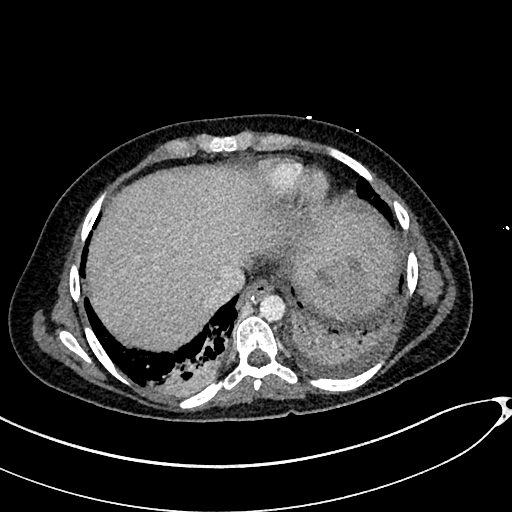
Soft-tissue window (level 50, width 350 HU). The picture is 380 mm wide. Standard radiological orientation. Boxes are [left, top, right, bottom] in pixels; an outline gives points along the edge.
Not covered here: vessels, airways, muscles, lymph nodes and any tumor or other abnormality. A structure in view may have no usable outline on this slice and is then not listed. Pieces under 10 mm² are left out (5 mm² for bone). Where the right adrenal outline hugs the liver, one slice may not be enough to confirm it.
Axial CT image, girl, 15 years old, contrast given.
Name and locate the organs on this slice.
| Label | Position |
|---|---|
| Spinal canal | outline 256,349 261,349 266,353 267,361 264,365 253,366 249,363 249,354 |
| Right lung | outline 91,312 97,317 107,332 127,350 135,349 156,354 164,352 173,354 188,344 206,327 209,332 205,335 200,349 192,357 186,357 181,361 175,362 171,369 159,379 148,379 143,384 140,384 133,380 110,357 92,328 88,318; outline 232,301 234,303 233,306 236,312 236,315 232,322 232,326 228,326 220,331 216,331 218,326 213,325 210,322 210,320 220,308 |
| Left lung | outline 360,179 363,179 371,187 373,192 386,204 390,212 389,218 372,203 371,201 374,198 373,196 366,199 358,194 356,187 |
| Heart | outline 278,153 310,158 329,171 334,181 333,190 321,207 309,212 295,211 265,194 250,181 245,170 247,162 260,155 |
| Esophagus | outline 264,278 270,279 274,282 276,287 275,290 254,303 248,302 244,296 245,287 255,280 |
| Liver | outline 219,163 236,165 258,192 282,207 289,223 285,240 277,251 245,268 242,288 222,304 189,341 172,352 129,348 107,328 88,297 85,272 94,230 116,196 136,180 173,167; outline 332,205 358,206 371,213 383,225 389,237 391,256 387,283 369,262 355,254 327,259 295,279 292,255 296,239 305,223 317,211 |
| Spleen | outline 346,256 365,262 379,277 386,292 385,303 378,312 354,322 339,322 323,316 310,307 297,292 298,284 313,270 |
| Bones | outline 61,332 68,332 72,335 78,345 89,358 90,360 88,362 71,350 61,340; outline 73,266 75,266 77,270 79,280 79,295 76,300 72,297 69,287 69,276; outline 102,196 103,197 101,200 99,211 87,235 84,239 82,239 82,226 86,216; outline 86,328 91,330 111,361 114,369 126,381 126,383 113,375 98,359 87,340 85,331; outline 253,316 262,320 270,329 276,346 276,353 273,358 281,366 289,369 295,375 296,381 291,383 277,374 269,373 258,379 261,383 255,389 253,383 257,378 246,375 229,389 222,385 207,401 189,408 182,407 180,405 182,402 198,394 209,385 223,383 238,367 240,353 236,346 237,338 235,333 244,320 with a hole 256,340 260,344 259,346 272,359 269,364 260,368 250,366 246,362 248,354 255,347; outline 225,138 231,138 235,141 234,149 226,150 222,148 219,151 217,151 214,150 212,146 210,146 214,139 222,140; outline 378,364 380,365 379,367 368,379 360,385 349,390 326,390 312,383 312,381 320,379 339,380 352,378 366,372; outline 333,150 344,154 356,161 367,170 371,178 366,178 346,163 334,156 332,154; outline 394,202 397,202 406,211 408,215 409,222 406,228 402,226 396,215 394,209; outline 411,253 413,253 415,256 417,262 417,280 413,291 410,292 407,281 407,263 408,256 |
| Skin surface | outline 253,114 300,116 351,130 383,150 416,182 452,229 469,269 471,319 458,349 428,371 362,401 318,413 255,421 184,423 136,417 72,397 37,378 20,360 12,344 8,324 10,303 42,229 65,191 104,155 142,134 180,122 |